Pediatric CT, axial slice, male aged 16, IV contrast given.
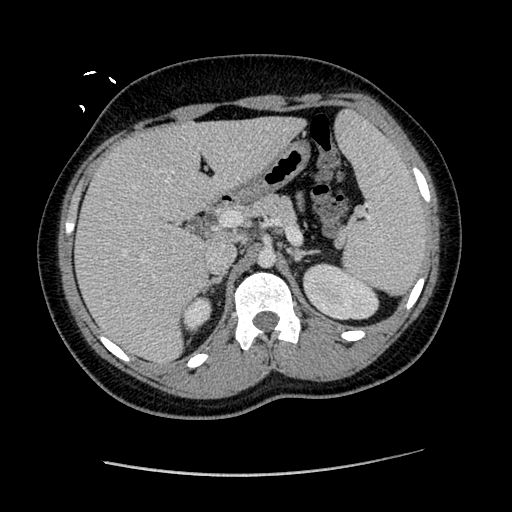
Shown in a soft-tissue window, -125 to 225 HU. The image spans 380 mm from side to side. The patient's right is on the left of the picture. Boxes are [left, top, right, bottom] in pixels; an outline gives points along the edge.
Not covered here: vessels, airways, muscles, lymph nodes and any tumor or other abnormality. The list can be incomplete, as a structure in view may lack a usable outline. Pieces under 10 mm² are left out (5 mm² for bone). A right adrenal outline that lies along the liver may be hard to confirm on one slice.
On this slice:
- Liver: outline 268,117 290,117 306,122 258,172 185,222 203,240 209,280 186,302 179,315 183,341 180,355 172,361 157,363 135,354 96,323 76,272 75,248 80,217 99,166 122,141 144,130 174,124
- Right kidney: outline 199,297 203,297 208,300 210,311 205,321 195,331 192,332 186,326 184,315 189,305 196,298
- Gallbladder: [190, 219, 199, 229]
- Stomach: outline 298,141 305,141 308,143 309,156 304,165 289,180 277,189 247,203 233,204 231,202 232,195 238,189 261,174 289,145
- Vertebral canal: outline 262,311 272,311 278,315 278,321 274,328 270,330 263,330 253,323 252,321 254,316
- Pancreas: outline 276,193 281,196 286,196 290,200 297,221 298,226 296,228 288,229 275,219 268,216 257,216 252,211 253,206 258,201 271,194
- Small bowel: [296, 190, 306, 212]
- Left kidney: outline 322,264 337,268 368,287 377,299 375,310 363,317 342,319 328,315 317,308 309,298 303,282 309,268
- Large bowel: outline 319,111 324,111 331,116 333,136 343,161 339,186 351,201 351,208 345,221 336,236 331,239 324,233 320,219 311,202 319,153 309,135 309,125 312,115
- Spleen: outline 345,109 363,116 395,147 409,172 422,207 425,249 410,286 400,295 364,281 343,265 350,227 367,214 367,202 354,167 335,136 336,116
- Bone: [66, 223, 73, 231]; outline 103,337 115,344 128,357 128,359 126,361 112,353 102,342 101,339; outline 199,353 203,353 207,357 198,366 190,367 188,365 189,360; outline 259,273 271,274 279,278 287,287 293,312 299,321 296,342 279,337 280,331 275,328 279,316 268,309 259,311 252,318 252,323 261,333 253,338 249,347 244,349 237,340 238,316 235,294 247,278; outline 352,330 360,330 364,334 357,340 347,340 342,337 342,334 344,332; outline 420,279 423,280 421,290 416,300 409,308 407,307 409,296 414,286; outline 414,168 417,169 425,179 429,191 428,200 426,200 420,192 414,174
- Body surface (skin): outline 232,54 284,54 330,62 367,79 402,107 435,143 451,175 461,219 459,266 434,337 423,353 394,377 348,395 320,399 285,397 221,419 162,417 130,407 111,396 73,357 54,325 42,290 38,270 38,232 46,202 60,173 97,117 119,91 136,79 171,64